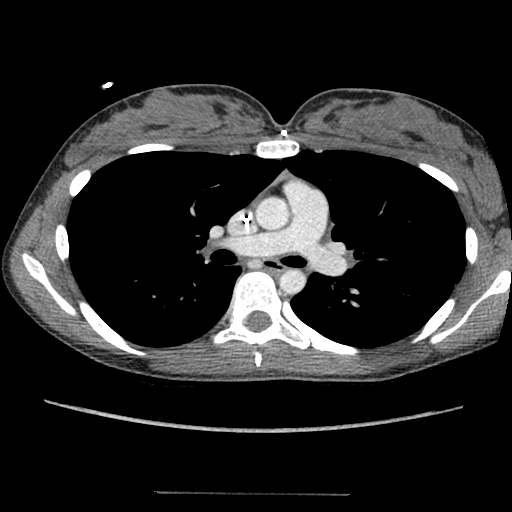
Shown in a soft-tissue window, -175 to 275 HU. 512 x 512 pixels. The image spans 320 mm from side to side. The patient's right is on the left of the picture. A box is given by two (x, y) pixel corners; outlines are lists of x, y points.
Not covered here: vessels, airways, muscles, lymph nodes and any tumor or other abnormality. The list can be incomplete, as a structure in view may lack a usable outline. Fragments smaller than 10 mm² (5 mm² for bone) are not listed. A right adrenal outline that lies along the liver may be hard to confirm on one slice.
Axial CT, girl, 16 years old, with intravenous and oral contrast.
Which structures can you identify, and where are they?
The right breast is at outline (188, 84) (222, 85) (248, 94) (269, 115) (268, 129) (256, 135) (233, 138) (148, 135) (119, 139) (100, 147) (75, 167) (66, 168) (61, 164) (60, 153) (66, 141) (96, 114) (142, 92). The right lung is at outline (147, 152) (246, 155) (271, 162) (271, 180) (223, 224) (214, 223) (207, 232) (204, 245) (195, 251) (206, 265) (213, 263) (212, 255) (217, 250) (226, 250) (233, 255) (235, 260) (232, 263) (221, 264) (240, 269) (225, 310) (206, 331) (176, 345) (143, 345) (121, 335) (86, 298) (70, 262) (68, 217) (74, 199) (105, 166) (121, 158) with a hole (219, 181) (222, 183) (219, 186) (206, 190) (198, 198) (196, 216) (191, 216) (188, 208) (201, 188). Spinal canal at (245, 310)-(269, 330). Esophagus at (261, 257)-(284, 271). Left lung at outline (305, 150) (316, 154) (331, 150) (360, 152) (392, 158) (424, 172) (451, 193) (465, 226) (463, 270) (445, 300) (414, 331) (380, 345) (349, 345) (323, 335) (303, 321) (292, 308) (292, 299) (305, 288) (313, 274) (338, 279) (329, 285) (332, 290) (349, 270) (366, 259) (356, 258) (355, 247) (349, 248) (342, 240) (332, 237) (336, 224) (323, 189) (285, 165) (285, 158) (293, 158) with a hole (385, 199) (388, 202) (384, 212) (377, 217) with a hole (343, 285) (353, 285) (361, 293) (351, 296) (341, 288) with a hole (346, 295) (361, 306) (354, 308) (347, 302) (343, 304) (341, 299); (287, 256)-(304, 267). Left breast: outline (334, 89) (383, 90) (415, 96) (443, 108) (469, 125) (488, 145) (501, 171) (506, 195) (503, 217) (493, 222) (481, 219) (459, 174) (436, 155) (295, 129) (293, 119) (297, 111) (318, 94). The bones are at outline (23, 254) (27, 254) (41, 264) (50, 285) (73, 308) (75, 312) (74, 314) (68, 313) (64, 310) (54, 299) (45, 286) (30, 274) (24, 263) (22, 257); (55, 225)-(68, 259); outline (84, 170) (89, 171) (89, 179) (76, 194) (72, 195) (69, 192) (69, 186) (71, 181) (80, 172); outline (81, 303) (84, 303) (91, 308) (130, 348) (143, 354) (141, 355) (128, 352) (105, 340) (89, 324) (85, 318) (80, 308); outline (150, 143) (164, 144) (170, 146) (171, 148) (154, 149) (135, 153) (129, 152) (132, 148) (136, 146); outline (250, 272) (266, 274) (272, 280) (274, 289) (279, 292) (277, 300) (282, 305) (288, 306) (300, 321) (325, 338) (353, 348) (355, 353) (339, 354) (319, 350) (311, 342) (302, 349) (279, 338) (272, 338) (262, 344) (256, 342) (249, 344) (238, 339) (216, 343) (215, 336) (227, 329) (232, 322) (236, 285) (241, 277) with a hole (255, 309) (267, 312) (272, 322) (269, 327) (256, 333) (242, 325) (246, 315); (255, 352)-(261, 365); (257, 140)-(298, 157); outline (448, 300) (453, 300) (454, 303) (447, 317) (430, 334) (414, 341) (422, 332) (428, 321); outline (420, 164) (430, 165) (448, 175) (454, 181) (457, 186) (457, 190) (450, 188) (426, 172) (420, 167); outline (504, 270) (507, 270) (509, 273) (508, 288) (504, 292) (491, 294) (482, 299) (477, 303) (465, 321) (460, 326) (441, 340) (433, 343) (431, 339) (436, 334) (453, 327) (464, 316) (471, 305) (485, 293) (498, 274); (466, 228)-(477, 262). The skin surface is at outline (174, 84) (220, 84) (237, 88) (253, 97) (278, 120) (289, 118) (310, 98) (327, 90) (375, 88) (423, 98) (467, 122) (486, 141) (498, 161) (506, 189) (505, 203) (510, 213) (510, 299) (494, 342) (473, 355) (384, 383) (209, 383) (156, 379) (102, 365) (40, 326) (1, 281) (1, 249) (24, 204) (58, 150) (84, 122) (121, 98).